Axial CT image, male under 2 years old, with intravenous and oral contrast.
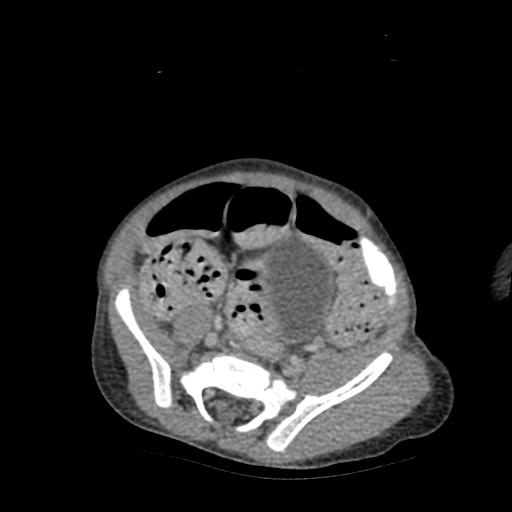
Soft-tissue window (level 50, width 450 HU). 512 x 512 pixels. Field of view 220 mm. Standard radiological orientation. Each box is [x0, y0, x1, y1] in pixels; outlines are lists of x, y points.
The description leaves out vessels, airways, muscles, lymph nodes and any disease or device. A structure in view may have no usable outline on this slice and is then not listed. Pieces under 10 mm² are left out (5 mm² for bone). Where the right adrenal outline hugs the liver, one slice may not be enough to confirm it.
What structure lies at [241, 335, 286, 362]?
Rectum.
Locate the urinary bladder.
Outline 289,237 299,237 318,251 329,264 333,276 333,294 323,322 311,339 300,343 288,343 284,339 266,268 267,251 275,243.
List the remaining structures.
Large intestine: outline 208,181 276,186 302,192 356,229 369,279 384,288 387,307 385,328 373,339 355,347 339,348 330,344 323,334 324,323 337,295 353,291 354,276 348,272 336,274 329,260 300,235 289,235 257,249 243,249 235,243 226,227 215,238 203,239 222,255 227,265 228,279 219,300 214,305 186,305 169,320 156,321 146,311 137,293 140,265 150,255 138,251 138,240 153,214 163,204; outline 262,252 265,252 266,278 281,337 270,333 251,333 243,339 234,340 228,332 224,318 224,301 228,286 238,263 246,256
Small intestine: [335, 274, 353, 292]; outline 363,236 369,238 383,251 393,272 395,286 390,306 388,305 386,299 386,288 383,285 380,286 375,284 372,281 368,272 361,243 361,238
Bones: outline 123,289 128,291 131,311 137,326 150,345 169,366 170,404 166,407 160,406 156,402 154,394 153,371 148,356 117,310 115,303 116,298; outline 219,356 233,356 259,366 269,374 268,388 272,387 275,380 281,380 289,390 295,393 294,397 286,400 273,417 264,419 252,429 239,431 237,428 249,423 265,409 264,403 253,397 235,395 217,386 207,386 201,390 203,407 211,419 206,419 181,380 184,375 193,372 203,363 211,362; outline 384,352 391,356 391,360 369,385 315,415 282,450 277,451 267,444 269,436 283,420 294,413 297,405 307,395 319,397 345,385
Skin surface: outline 237,160 266,160 317,176 350,191 371,210 409,279 415,302 415,333 444,364 452,381 453,404 438,427 402,439 371,457 320,467 286,468 231,459 145,429 122,416 107,401 94,375 92,338 98,301 98,272 112,236 136,207 159,190 196,172; outline 507,247 510,249 511,254 511,263 507,278 507,290 505,297 501,301 495,302 482,293 481,286 490,278 496,260 500,253